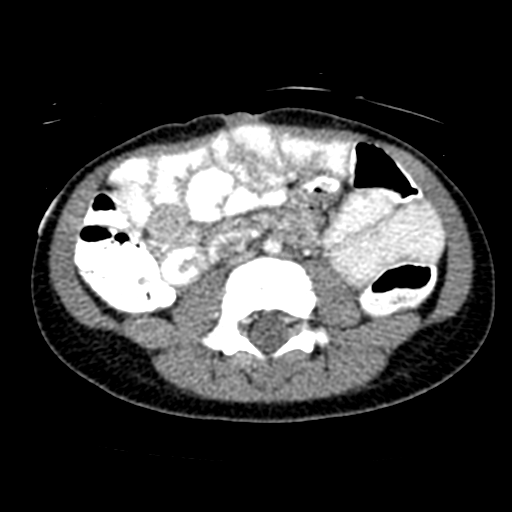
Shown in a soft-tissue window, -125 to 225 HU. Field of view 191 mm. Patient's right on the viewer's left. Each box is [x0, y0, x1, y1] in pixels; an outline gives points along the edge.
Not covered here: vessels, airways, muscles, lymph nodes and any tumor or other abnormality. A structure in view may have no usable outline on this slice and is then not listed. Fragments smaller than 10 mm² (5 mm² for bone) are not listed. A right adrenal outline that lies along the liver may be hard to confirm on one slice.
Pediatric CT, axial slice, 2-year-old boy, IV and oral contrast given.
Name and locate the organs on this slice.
Small intestine: outline 248,122 266,124 279,132 297,136 350,140 346,177 343,180 324,171 305,171 287,185 285,200 269,210 268,229 263,236 190,286 175,287 162,277 160,264 144,235 128,220 106,179 119,163 130,156 195,148 225,128; outline 350,192 382,194 397,205 426,199 439,216 445,236 445,246 438,261 397,259 381,267 360,289 349,286 329,263 317,240 328,226 330,210
Large intestine: outline 101,189 108,190 115,197 123,216 140,233 145,247 157,263 161,279 175,289 176,298 169,307 153,313 124,313 103,302 79,275 74,261 78,228 93,194; outline 356,139 371,140 383,146 404,167 422,196 399,203 381,191 348,190 325,213 325,226 308,246 295,248 279,240 269,224 272,211 285,203 292,188 307,173 332,176 345,183; outline 401,261 417,261 437,266 436,280 431,292 421,304 410,311 378,318 368,317 361,310 358,302 361,291 385,267
Bones: outline 261,258 291,262 304,270 311,283 310,290 316,298 308,316 303,318 282,309 262,308 251,311 244,321 238,320 236,327 239,333 262,357 245,350 228,355 221,349 210,347 204,339 220,322 223,297 230,275 238,267; [275, 328, 327, 355]
Skin surface: outline 284,106 339,114 400,140 435,163 463,193 485,233 495,275 493,318 474,356 439,385 406,401 356,415 290,423 203,420 161,413 115,397 71,370 45,341 36,321 31,297 31,267 38,229 60,189 79,169 100,154 160,124 212,112